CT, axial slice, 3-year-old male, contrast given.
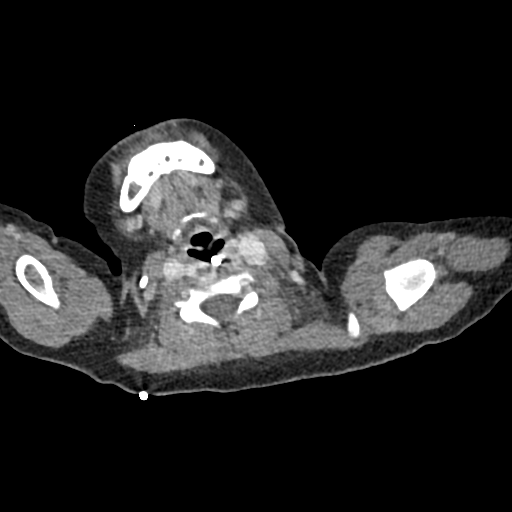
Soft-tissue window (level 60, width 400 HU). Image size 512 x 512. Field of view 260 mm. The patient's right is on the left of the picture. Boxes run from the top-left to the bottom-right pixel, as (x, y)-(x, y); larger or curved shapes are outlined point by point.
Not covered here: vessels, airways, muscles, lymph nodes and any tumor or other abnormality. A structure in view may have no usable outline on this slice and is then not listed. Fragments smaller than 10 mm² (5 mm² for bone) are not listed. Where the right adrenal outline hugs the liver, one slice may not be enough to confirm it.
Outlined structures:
Vertebral canal at (200, 294)-(241, 320). The esophagus is at (206, 253)-(241, 273). Bone: outline (23, 255) (29, 255) (35, 258) (46, 269) (51, 279) (52, 288) (59, 302) (57, 307) (51, 306) (35, 297) (23, 286) (18, 279) (16, 274) (16, 262); outline (176, 141) (184, 141) (201, 150) (212, 161) (213, 171) (201, 173) (175, 169) (160, 174) (138, 204) (132, 210) (124, 211) (119, 202) (130, 160) (154, 144); outline (245, 272) (249, 274) (252, 279) (250, 280) (243, 278) (242, 280) (246, 283) (240, 287) (237, 293) (215, 293) (206, 297) (200, 302) (200, 310) (212, 318) (217, 323) (216, 325) (199, 321) (187, 322) (181, 317) (181, 309) (175, 303) (178, 301) (186, 301) (190, 297) (189, 291) (191, 289) (206, 291) (208, 289) (207, 287) (212, 284) (230, 276) (236, 276); (182, 212)-(205, 221); (238, 291)-(257, 313); (348, 314)-(359, 335); (384, 259)-(435, 310). Body surface (skin): outline (176, 118) (198, 120) (213, 126) (246, 154) (273, 197) (290, 235) (311, 257) (321, 256) (346, 233) (371, 223) (509, 215) (510, 295) (456, 336) (393, 361) (339, 375) (239, 391) (141, 396) (1, 343) (1, 204) (25, 212) (64, 236) (91, 243) (94, 233) (84, 212) (83, 194) (86, 179) (96, 161) (127, 135).